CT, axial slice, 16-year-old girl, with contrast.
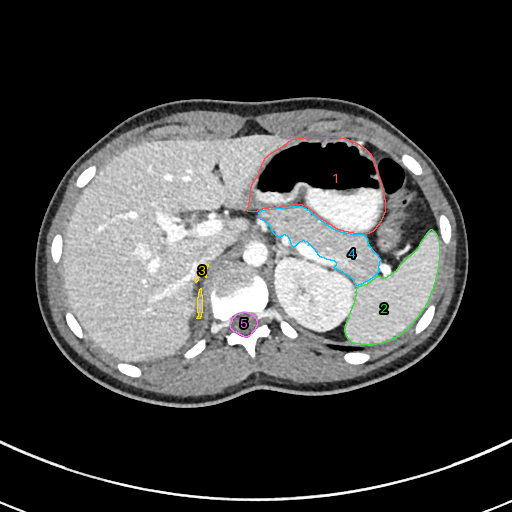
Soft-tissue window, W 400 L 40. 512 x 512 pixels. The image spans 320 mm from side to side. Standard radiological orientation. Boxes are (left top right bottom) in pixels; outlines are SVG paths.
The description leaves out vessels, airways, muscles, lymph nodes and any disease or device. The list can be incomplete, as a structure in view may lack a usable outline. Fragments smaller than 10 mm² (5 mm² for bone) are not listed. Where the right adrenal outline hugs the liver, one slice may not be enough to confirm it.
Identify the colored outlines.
1: stomach
2: spleen
3: right adrenal gland
4: pancreas
5: spinal canal
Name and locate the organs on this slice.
Spinal canal at (230 312 257 336). The liver is at outline M252 135L280 137L286 141L262 159L249 186L244 209L221 206L183 213L154 211L158 227L174 235H216L235 218L242 217L248 222L247 230L219 256L197 267L193 290L182 308V317L190 330L183 347L165 359L143 363L124 361L102 349L77 318L64 283L66 229L80 195L111 161L134 146L152 142L237 139Z. The spleen is at outline M430 229L436 233L439 241V262L433 289L421 313L405 331L388 341L376 344L351 342L344 328L356 288L376 276L384 278L395 271L418 247Z. Stomach: outline M306 137L345 138L371 154L385 199V212L373 231L353 233L337 229L301 204L246 210L251 184L264 158L291 139Z. The pancreas is at outline M290 206L306 208L338 231L364 235L380 258L378 272L369 280L356 285L349 276L333 267L336 264L333 260L319 256L303 240L293 247L286 235L280 237L275 235L258 215L261 210Z. Large intestine at outline M382 155L393 158L407 170L408 186L416 193L408 211L403 239L394 250L386 254L378 250L374 238L387 211L386 195L376 162L378 157Z. Right adrenal gland: (195 264 208 282); (196 288 202 318). Left adrenal gland at (274 242 301 263). Right kidney: (184 297 196 319). Left kidney: outline M285 257L298 258L326 270L339 272L352 282L354 294L351 306L346 316L335 327L315 331L295 321L284 310L276 294L275 271L276 266Z. Skeleton at (51 235 62 262); (66 313 82 337); (76 166 95 187); (118 363 140 377); (185 340 205 358); outline M255 276L261 278L267 288L268 295L264 309L267 310L273 308L277 312L279 318L277 319L274 317L269 321L264 320L261 322L254 312L239 311L228 319L229 324L223 332L219 330L216 333H213L211 331L212 324L214 322L218 324L221 321L214 316L211 293L214 290L215 295L218 298H222L232 294L237 288H243L250 285Z; outline M263 325H265L268 328L269 332L266 336L257 338L254 346L255 353L253 356H251L245 347L240 343H235L232 345L228 343L227 337L232 333H235L242 337H249L257 328Z; (281 321 297 338); (344 353 369 364); (402 155 421 174); outline M430 306L434 307V313L431 321L425 328L417 333L415 329L417 323Z; (439 215 451 242). The outer skin contour is at outline M301 97L345 100L375 112L419 148L449 186L465 225L467 275L457 311L440 340L421 359L395 375L357 389L327 395H299L263 389L212 405L172 407L126 397L88 377L51 337L36 294L34 268L40 227L52 196L67 171L119 124L160 104L190 99L260 102Z.